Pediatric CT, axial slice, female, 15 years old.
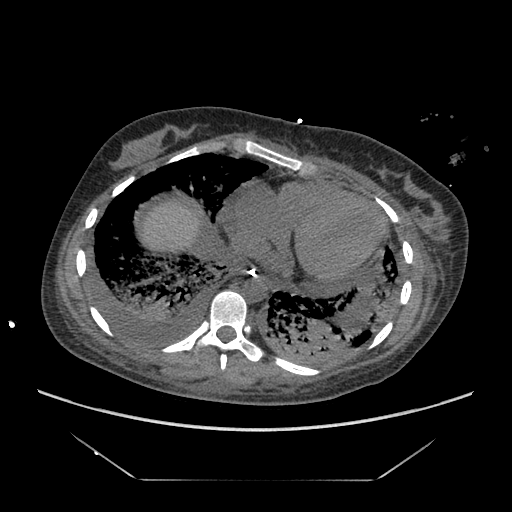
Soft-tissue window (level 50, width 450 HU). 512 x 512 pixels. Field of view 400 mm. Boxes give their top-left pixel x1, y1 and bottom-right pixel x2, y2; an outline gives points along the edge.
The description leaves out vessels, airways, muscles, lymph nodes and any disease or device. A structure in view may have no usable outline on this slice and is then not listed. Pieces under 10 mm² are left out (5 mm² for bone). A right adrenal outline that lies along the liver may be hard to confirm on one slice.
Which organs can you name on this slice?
Spinal canal, right lung, heart, esophagus, right breast, left breast and liver.
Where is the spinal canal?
At x1=217 y1=325 x2=235 y2=341.
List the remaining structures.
- Right lung: outline [210, 152, 254, 160, 264, 164, 266, 169, 243, 181, 223, 199, 216, 211, 205, 206, 191, 185, 189, 191, 173, 185, 139, 203, 131, 223, 141, 252, 138, 259, 142, 275, 138, 279, 104, 278, 96, 264, 94, 231, 111, 201, 133, 182, 162, 166]
- Heart: outline [276, 178, 329, 182, 371, 199, 381, 207, 387, 220, 380, 244, 358, 268, 328, 280, 285, 275, 259, 265, 231, 241, 225, 227, 225, 216, 234, 198, 245, 187, 258, 180]
- Esophagus: x1=236 y1=264 x2=259 y2=281
- Right breast: outline [201, 108, 226, 108, 233, 111, 237, 119, 236, 128, 174, 149, 110, 178, 100, 177, 95, 172, 92, 160, 96, 152, 124, 126, 159, 113]
- Left breast: outline [358, 138, 370, 138, 399, 153, 456, 198, 466, 220, 466, 239, 460, 248, 441, 250, 435, 247, 404, 207, 353, 165, 350, 154]
- Liver: outline [173, 198, 184, 198, 193, 203, 201, 213, 201, 225, 195, 239, 185, 248, 170, 254, 158, 253, 150, 250, 144, 243, 142, 226, 147, 213, 152, 207]
- Bones: x1=76 y1=251 x2=85 y2=274; x1=86 y1=209 x2=97 y2=227; outline [92, 308, 94, 308, 103, 318, 108, 326, 109, 333, 103, 330, 93, 318, 91, 313]; x1=113 y1=178 x2=133 y2=195; outline [222, 292, 234, 292, 243, 299, 245, 303, 243, 326, 249, 329, 243, 329, 242, 335, 259, 349, 261, 356, 256, 361, 253, 361, 238, 349, 224, 349, 214, 344, 204, 344, 200, 341, 202, 338, 200, 335, 189, 349, 165, 351, 168, 346, 185, 339, 203, 323, 210, 321, 212, 303] with a hole [222, 325, 230, 325, 236, 332, 236, 337, 230, 342, 222, 343, 215, 334, 216, 330]; x1=172 y1=148 x2=196 y2=160; x1=220 y1=355 x2=226 y2=368; outline [248, 142, 256, 144, 286, 158, 296, 160, 300, 163, 300, 165, 296, 169, 294, 169, 287, 165, 282, 165, 267, 159, 263, 156, 251, 153, 246, 148, 246, 144]; outline [277, 359, 282, 359, 299, 366, 313, 369, 316, 371, 316, 373, 312, 375, 303, 375, 288, 371, 276, 362]; outline [387, 324, 391, 324, 391, 329, 388, 334, 379, 343, 372, 345, 375, 337]; outline [378, 199, 387, 204, 394, 211, 397, 216, 397, 220, 392, 220, 377, 201]; x1=400 y1=282 x2=411 y2=303; x1=403 y1=242 x2=412 y2=262
- Skin surface: outline [199, 106, 232, 108, 362, 134, 400, 152, 454, 194, 465, 214, 468, 232, 461, 284, 439, 326, 398, 371, 377, 383, 315, 403, 220, 403, 171, 395, 139, 385, 79, 358, 55, 338, 42, 309, 44, 264, 64, 209, 89, 164, 105, 142, 129, 123, 157, 112]